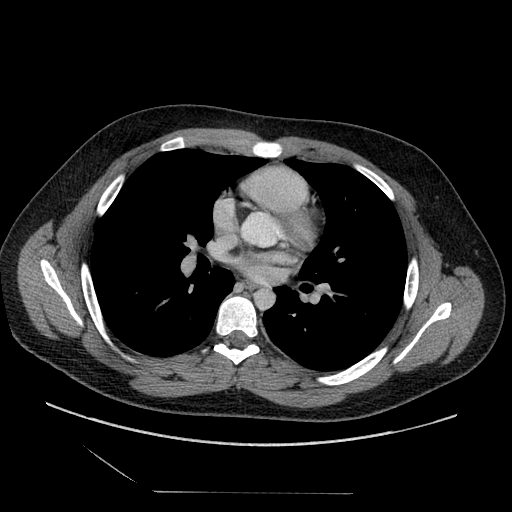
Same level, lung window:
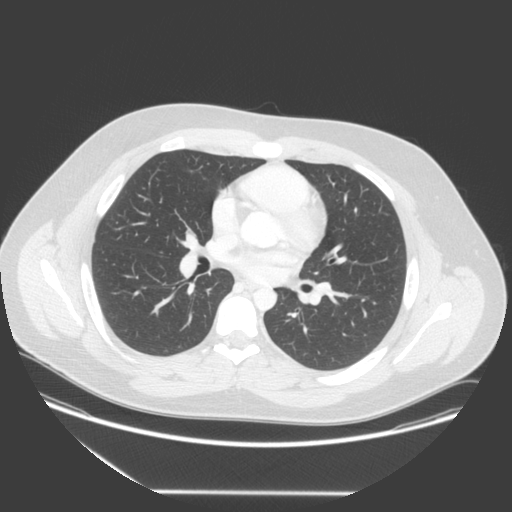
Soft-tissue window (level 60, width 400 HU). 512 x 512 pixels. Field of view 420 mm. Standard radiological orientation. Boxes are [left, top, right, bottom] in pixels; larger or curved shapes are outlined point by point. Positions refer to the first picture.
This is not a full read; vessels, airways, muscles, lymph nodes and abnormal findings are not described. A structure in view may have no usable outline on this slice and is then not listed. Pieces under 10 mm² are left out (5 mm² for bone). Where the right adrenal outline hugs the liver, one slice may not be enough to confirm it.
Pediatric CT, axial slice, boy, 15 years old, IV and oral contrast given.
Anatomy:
[{"structure": "right lung", "location": ["outline 185,148 220,156 260,158 264,163 219,191 211,208 213,233 210,239 201,244 188,228 182,242 188,251 179,262 179,270 186,278 194,273 199,257 208,260 210,269 224,268 233,277 231,290 217,306 209,332 202,341 179,353 149,355 127,345 106,321 92,278 92,245 100,219 126,181 155,154 with a hole 191,282 194,290 189,294 187,287 with a hole 167,297 170,299 155,312 156,305"], "area": "144.6 cm²"},
{"structure": "heart", "location": ["outline 274,162 285,164 312,186 322,205 324,221 313,248 285,279 262,280 229,267 217,257 213,209 217,198 229,185"], "area": "67.5 cm²"},
{"structure": "spinal canal", "location": ["[227, 330, 247, 347]"]},
{"structure": "esophagus", "location": ["[241, 279, 257, 290]"]},
{"structure": "left lung", "location": ["outline 290,160 340,164 358,172 387,197 403,232 407,261 397,316 383,338 366,355 339,369 313,369 299,363 270,338 264,324 264,313 275,304 278,297 275,290 280,286 295,292 302,303 314,306 324,295 335,304 335,296 348,296 335,291 327,281 316,282 299,276 306,259 324,235 326,210 319,193 288,164 with a hole 337,245 341,247 336,254 346,258 340,264 330,253 with a hole 294,311 298,313 294,318 288,315", "[302, 285, 310, 291]"], "area": "121.2 cm²"},
{"structure": "bones", "location": ["outline 42,260 45,260 55,272 59,284 62,290 69,298 74,311 81,320 81,324 70,313 63,298 45,280 41,266", "outline 84,265 87,268 91,280 95,298 100,309 103,331 108,340 102,335 97,328 84,297 81,279 82,267", "outline 120,176 122,178 122,184 107,208 102,213 100,213 98,211 98,204 103,193 111,184 112,180 115,177", "[162, 137, 183, 149]", "outline 219,344 223,344 230,350 236,349 241,351 251,344 253,344 258,347 259,351 245,357 237,363 234,363 231,359 217,352 214,349 214,347", "[217, 296, 256, 336]", "[254, 143, 280, 156]", "outline 383,348 385,348 385,352 377,363 365,373 356,378 339,384 329,384 320,381 320,378 333,376 343,372 366,357", "outline 357,166 366,168 378,176 389,187 393,194 393,197 390,198 369,177 360,171 357,168", "outline 443,303 449,303 451,305 449,315 446,318 437,319 429,324 405,355 398,361 394,362 394,360 411,343 437,308", "[404, 259, 418, 308]"]},
{"structure": "skin surface", "location": ["outline 172,104 200,104 265,116 344,122 383,132 424,152 452,184 487,241 501,272 505,307 499,332 487,355 452,383 386,413 344,423 292,423 286,420 188,417 138,409 83,387 26,350 12,332 2,295 1,242 32,197 90,137 119,118 147,108"]}]